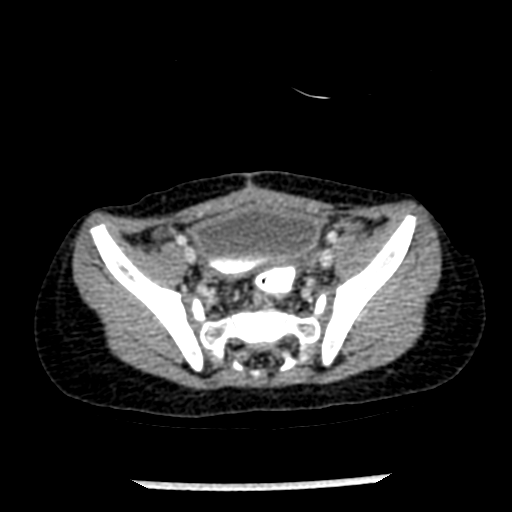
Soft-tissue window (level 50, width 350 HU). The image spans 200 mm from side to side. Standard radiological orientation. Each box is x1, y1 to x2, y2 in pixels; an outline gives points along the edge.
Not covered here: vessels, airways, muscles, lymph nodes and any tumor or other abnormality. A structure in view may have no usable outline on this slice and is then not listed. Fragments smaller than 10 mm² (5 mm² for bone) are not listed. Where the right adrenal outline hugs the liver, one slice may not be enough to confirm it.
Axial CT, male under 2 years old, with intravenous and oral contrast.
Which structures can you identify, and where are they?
Small intestine at x1=151 y1=224 x2=170 y2=239. The urinary bladder is at outline [245, 203, 268, 204, 319, 217, 323, 227, 317, 243, 300, 259, 273, 263, 242, 279, 218, 277, 205, 265, 186, 228]; about 11.2 cm² on this slice. Large intestine at outline [285, 263, 293, 263, 297, 267, 297, 273, 293, 287, 287, 295, 273, 295, 267, 293, 256, 285, 255, 279, 259, 273, 271, 266]; x1=339 y1=218 x2=364 y2=231; about 2.1 cm² on this slice. Skeleton: outline [101, 224, 105, 226, 122, 253, 141, 273, 160, 287, 180, 295, 186, 321, 202, 355, 202, 366, 199, 370, 185, 358, 170, 333, 152, 311, 121, 284, 108, 269, 90, 231]; x1=192 y1=299 x2=204 y2=320; outline [260, 311, 275, 311, 301, 319, 313, 317, 319, 325, 319, 336, 315, 341, 306, 343, 303, 348, 300, 339, 294, 333, 286, 333, 271, 342, 251, 343, 236, 336, 230, 336, 223, 344, 221, 357, 218, 357, 202, 343, 200, 332, 206, 322, 218, 322, 242, 312]; x1=281 y1=356 x2=295 y2=370; x1=314 y1=294 x2=325 y2=314; outline [408, 215, 415, 218, 415, 225, 403, 259, 391, 276, 366, 302, 336, 354, 328, 364, 325, 364, 322, 359, 322, 343, 333, 313, 337, 288, 361, 272, 372, 261]. The outer skin contour is at outline [259, 170, 303, 174, 385, 192, 405, 193, 416, 198, 441, 225, 452, 243, 471, 255, 477, 265, 485, 302, 485, 325, 466, 365, 454, 377, 432, 389, 398, 397, 318, 409, 260, 410, 206, 417, 177, 417, 115, 409, 63, 393, 40, 362, 34, 339, 34, 312, 50, 263, 73, 224, 96, 208, 131, 204, 147, 194, 183, 182].